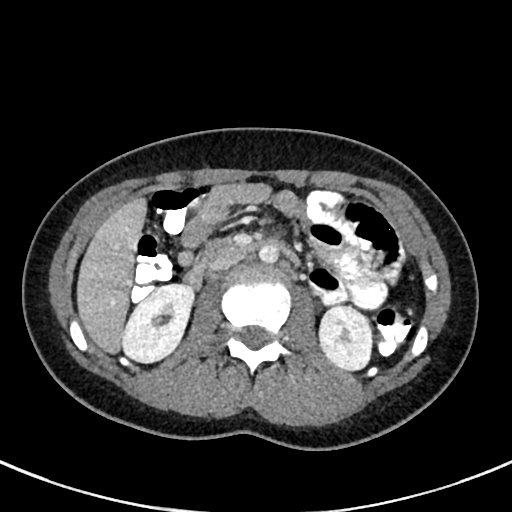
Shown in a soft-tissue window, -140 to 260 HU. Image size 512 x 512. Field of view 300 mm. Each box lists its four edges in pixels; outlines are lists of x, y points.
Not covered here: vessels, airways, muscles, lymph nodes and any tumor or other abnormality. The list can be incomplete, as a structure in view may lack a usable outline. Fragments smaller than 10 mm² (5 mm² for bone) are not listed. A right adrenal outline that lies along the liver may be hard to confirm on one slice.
CT, axial slice, female, 12 years old, contrast given.
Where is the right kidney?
Outline (169, 284) (186, 285) (194, 293) (189, 316) (178, 344) (166, 356) (153, 362) (143, 363) (131, 359) (124, 352) (122, 345) (128, 319) (141, 301) (156, 289).
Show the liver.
Outline (144, 197) (146, 211) (134, 244) (129, 303) (120, 346) (117, 352) (110, 354) (96, 344) (81, 319) (76, 293) (80, 267) (94, 234) (103, 222) (126, 204).
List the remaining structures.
Duodenum: outline (218, 236) (228, 236) (239, 246) (266, 238) (281, 240) (296, 253) (299, 257) (300, 264) (296, 265) (275, 245) (269, 244) (263, 245) (248, 253) (221, 255) (215, 257) (207, 265) (202, 275) (201, 290) (195, 291) (189, 284) (182, 280) (182, 277) (194, 264) (197, 254) (202, 246) (209, 239)
Small intestine: outline (232, 183) (268, 183) (275, 191) (289, 189) (303, 200) (312, 189) (318, 188) (374, 205) (391, 221) (403, 243) (406, 260) (397, 283) (388, 288) (385, 300) (372, 310) (346, 303) (322, 305) (312, 294) (307, 281) (309, 271) (320, 263) (311, 252) (298, 221) (284, 216) (269, 204) (234, 205) (223, 222) (197, 248) (192, 263) (180, 266) (176, 253) (188, 221) (213, 185)
Large intestine: left=131, top=230, right=173, bottom=305; left=150, top=185, right=208, bottom=238; left=372, top=303, right=414, bottom=358
Left kidney: outline (333, 306) (351, 307) (362, 314) (369, 323) (372, 336) (371, 354) (369, 361) (361, 369) (352, 371) (338, 367) (322, 352) (319, 342) (319, 326) (324, 314)
Bones: left=70, top=322, right=86, bottom=349; outline (260, 282) (272, 284) (278, 282) (289, 294) (287, 317) (276, 333) (257, 324) (243, 325) (239, 328) (234, 327) (222, 309) (223, 296) (231, 287) (237, 284) (252, 285); outline (231, 338) (241, 342) (252, 351) (259, 350) (264, 346) (277, 341) (288, 353) (281, 352) (274, 360) (264, 360) (260, 362) (252, 371) (244, 360) (239, 357) (233, 356) (230, 353) (230, 348) (227, 343); left=412, top=327, right=427, bottom=354; left=425, top=275, right=436, bottom=289
Skin surface: outline (246, 126) (326, 132) (363, 142) (389, 154) (407, 166) (441, 200) (467, 242) (478, 290) (477, 322) (471, 347) (442, 393) (410, 420) (383, 435) (350, 447) (325, 451) (294, 449) (251, 435) (201, 440) (154, 435) (108, 419) (77, 401) (48, 372) (32, 344) (22, 308) (22, 276) (36, 230) (55, 202) (98, 166) (140, 146) (201, 130)